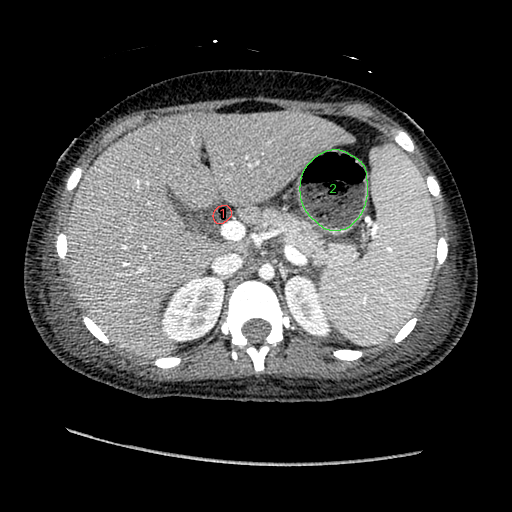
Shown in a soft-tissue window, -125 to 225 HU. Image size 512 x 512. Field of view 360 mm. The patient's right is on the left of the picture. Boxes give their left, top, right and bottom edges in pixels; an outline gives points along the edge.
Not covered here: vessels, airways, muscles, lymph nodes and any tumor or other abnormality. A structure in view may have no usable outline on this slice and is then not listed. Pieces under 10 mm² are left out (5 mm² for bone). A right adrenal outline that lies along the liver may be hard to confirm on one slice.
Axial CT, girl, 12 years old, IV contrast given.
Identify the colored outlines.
1: duodenum
2: stomach
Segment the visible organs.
- Liver: outline (276, 111) (312, 114) (342, 128) (355, 139) (317, 151) (284, 188) (260, 202) (237, 206) (221, 199) (211, 206) (196, 209) (174, 197) (172, 206) (175, 214) (188, 230) (228, 242) (230, 246) (209, 261) (204, 273) (192, 275) (177, 285) (161, 306) (158, 324) (162, 333) (177, 344) (172, 352) (147, 356) (125, 349) (87, 314) (70, 277) (70, 222) (76, 194) (86, 172) (111, 144) (151, 122) (175, 116)
- Right kidney: outline (199, 276) (214, 277) (223, 283) (224, 291) (219, 316) (214, 325) (202, 335) (185, 340) (170, 337) (162, 326) (163, 312) (177, 289) (185, 282)
- Gallbladder: outline (176, 202) (183, 204) (190, 211) (195, 220) (192, 224) (187, 224) (183, 222) (175, 208)
- Duodenum: left=212, top=205, right=231, bottom=223
- Pancreas: outline (250, 207) (274, 208) (295, 214) (309, 223) (324, 240) (352, 244) (358, 256) (354, 261) (336, 267) (324, 265) (313, 258) (285, 230) (256, 227) (243, 222) (238, 216) (238, 211) (242, 208)
- Spinal canal: left=241, top=319, right=270, bottom=343
- Left adrenal gland: left=279, top=268, right=291, bottom=280
- Left kidney: left=285, top=275, right=330, bottom=335
- Stomach: outline (331, 149) (339, 149) (354, 156) (361, 161) (366, 171) (367, 196) (363, 210) (349, 227) (340, 230) (325, 229) (312, 219) (302, 205) (299, 191) (300, 178) (306, 165) (318, 154)
- Spleen: outline (379, 139) (393, 143) (421, 173) (433, 210) (436, 244) (429, 282) (415, 310) (387, 338) (368, 345) (347, 339) (334, 328) (320, 302) (318, 283) (323, 271) (337, 270) (360, 260) (368, 245) (376, 224) (369, 152)
- Skeleton: left=56, top=234, right=67, bottom=257; left=67, top=168, right=81, bottom=189; outline (86, 317) (89, 318) (104, 333) (108, 340) (107, 343) (97, 338) (88, 329) (83, 320); left=156, top=357, right=180, bottom=368; outline (248, 281) (260, 282) (270, 288) (277, 299) (282, 312) (281, 316) (289, 320) (287, 327) (283, 324) (281, 325) (282, 338) (275, 343) (267, 341) (266, 339) (271, 331) (271, 324) (261, 317) (252, 317) (242, 323) (240, 330) (246, 342) (243, 346) (232, 342) (232, 335) (229, 330) (227, 333) (224, 333) (221, 329) (228, 316) (227, 312) (232, 293) (240, 284); outline (266, 346) (268, 350) (264, 356) (263, 369) (257, 371) (254, 368) (254, 363) (247, 352) (247, 349) (250, 348) (259, 352); left=334, top=349, right=361, bottom=360; outline (400, 132) (403, 132) (410, 139) (413, 145) (412, 150) (410, 151) (405, 149) (396, 141) (395, 138); outline (413, 318) (415, 318) (416, 322) (412, 330) (403, 339) (397, 342) (395, 340) (397, 333) (408, 321); left=427, top=177, right=439, bottom=195; left=437, top=238, right=447, bottom=263
- Outer skin contour: outline (230, 69) (290, 70) (357, 84) (404, 112) (436, 147) (461, 196) (477, 262) (477, 290) (471, 316) (454, 347) (436, 365) (379, 391) (328, 401) (140, 397) (78, 373) (58, 359) (45, 344) (26, 304) (24, 256) (38, 202) (62, 153) (97, 118) (131, 94) (176, 76)